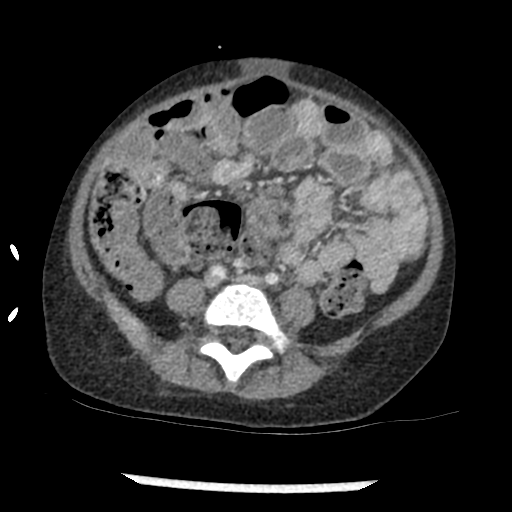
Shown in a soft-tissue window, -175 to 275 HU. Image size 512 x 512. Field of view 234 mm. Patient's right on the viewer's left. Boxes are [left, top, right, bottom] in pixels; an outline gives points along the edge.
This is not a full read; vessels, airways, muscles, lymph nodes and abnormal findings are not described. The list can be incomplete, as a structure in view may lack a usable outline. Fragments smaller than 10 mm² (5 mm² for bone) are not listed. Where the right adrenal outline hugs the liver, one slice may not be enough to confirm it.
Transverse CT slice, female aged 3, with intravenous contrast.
Outlined structures:
[{"structure": "large bowel", "location": ["outline 156,158 166,160 173,170 147,193 137,207 137,241 160,267 165,287 155,299 139,303 105,271 92,248 88,231 89,200 98,172 107,160 119,162 139,175", "outline 265,196 286,201 293,209 295,221 293,232 272,245 273,255 263,268 253,269 235,256 210,262 190,253 178,222 177,210 181,204 201,198 224,198 236,201 245,210 252,201", "outline 352,258 360,261 365,269 365,304 357,313 348,314 339,319 332,319 323,313 320,305 320,296 328,286 335,272"]},
{"structure": "small bowel", "location": ["outline 261,74 281,78 296,94 327,100 356,113 369,126 389,138 396,162 409,167 416,178 427,211 427,244 417,260 398,267 385,292 373,293 370,290 370,275 360,259 346,261 312,287 296,282 287,267 277,260 276,249 296,231 293,196 302,180 313,178 334,188 333,217 327,229 309,243 305,255 309,261 315,261 327,243 339,242 347,228 363,232 368,229 373,213 359,201 360,186 356,183 340,185 315,161 297,171 264,166 235,183 207,186 190,193 174,210 177,232 190,258 186,266 170,270 146,246 142,236 144,203 155,188 173,175 175,166 167,157 156,155 142,171 136,172 130,165 112,157 116,143 134,124 170,102 245,82"]},
{"structure": "bone", "location": ["outline 210,342 217,342 221,344 234,355 240,354 254,345 265,346 272,355 269,358 257,359 253,361 240,374 237,379 233,381 227,377 221,364 215,358 203,353 200,350 203,345", "outline 239,284 255,288 264,296 277,327 285,338 281,349 275,344 275,340 270,335 249,325 216,325 208,323 206,312 213,300 226,287"]},
{"structure": "body surface (skin)", "location": ["outline 246,57 312,64 339,74 365,90 392,112 417,140 432,163 447,197 455,236 455,274 445,335 430,360 391,400 375,413 359,420 305,428 254,428 133,411 96,400 71,387 58,374 48,354 42,307 44,261 60,203 81,160 122,111 163,80 197,64"]}]